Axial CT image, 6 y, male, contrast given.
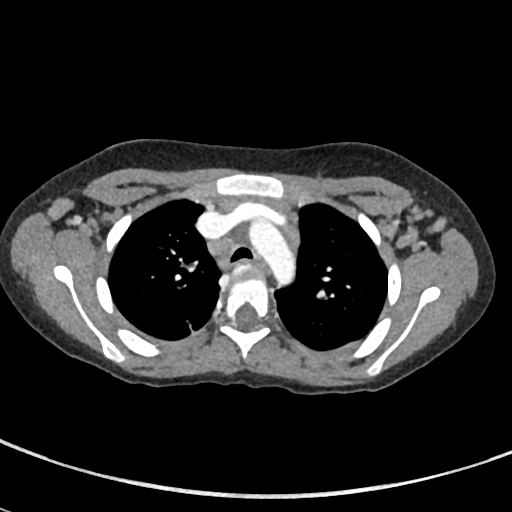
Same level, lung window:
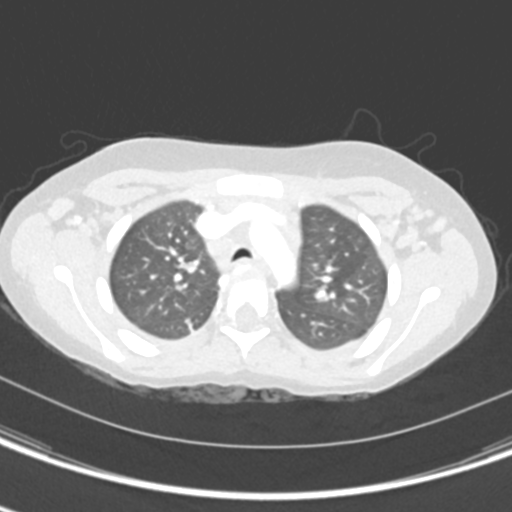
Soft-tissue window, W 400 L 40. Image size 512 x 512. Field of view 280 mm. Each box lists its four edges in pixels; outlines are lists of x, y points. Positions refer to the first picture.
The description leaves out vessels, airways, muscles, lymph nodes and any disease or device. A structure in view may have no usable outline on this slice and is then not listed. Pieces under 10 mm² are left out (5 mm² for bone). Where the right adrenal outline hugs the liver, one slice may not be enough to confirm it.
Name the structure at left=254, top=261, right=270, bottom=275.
Esophagus.
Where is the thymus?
Outline (242, 197) (265, 198) (284, 202) (296, 215) (297, 229) (299, 235) (297, 249) (294, 250) (291, 247) (286, 236) (284, 224) (287, 218) (273, 208) (260, 202) (243, 201) (230, 212) (228, 212) (220, 204) (224, 200).
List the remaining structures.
- Right lung: outline (183, 200) (201, 208) (192, 225) (218, 272) (217, 298) (201, 326) (194, 328) (187, 318) (185, 323) (189, 332) (176, 339) (167, 339) (141, 329) (120, 310) (110, 288) (110, 266) (120, 241) (138, 219) (167, 204) with a hole (171, 246) (185, 261) (199, 259) (198, 268) (191, 274) (178, 268) (177, 257) (167, 250)
- Spinal canal: outline (244, 304) (250, 305) (257, 314) (257, 323) (253, 329) (248, 331) (239, 328) (235, 317) (237, 310)
- Left lung: outline (312, 202) (329, 204) (354, 219) (374, 243) (387, 268) (386, 300) (374, 326) (362, 339) (326, 352) (310, 349) (286, 331) (274, 298) (274, 292) (294, 276) (299, 242) (298, 214) (304, 205)
- Skeleton: outline (59, 265) (66, 267) (72, 275) (73, 290) (85, 315) (92, 325) (123, 356) (122, 360) (118, 361) (110, 358) (104, 353) (100, 339) (82, 316) (74, 301) (69, 287) (55, 276) (54, 268); outline (98, 278) (102, 278) (107, 284) (112, 304) (111, 312) (106, 311) (99, 302) (96, 289) (96, 282); outline (125, 216) (129, 216) (131, 220) (119, 239) (111, 249) (108, 250) (108, 234) (114, 225); outline (120, 330) (127, 330) (135, 334) (151, 344) (157, 350) (157, 353) (151, 356) (145, 356) (130, 349) (119, 336) (118, 332); outline (235, 175) (251, 175) (273, 178) (279, 181) (281, 184) (281, 195) (279, 197) (276, 197) (271, 195) (261, 195) (258, 193) (220, 193) (218, 191) (217, 186) (218, 180); outline (223, 326) (227, 326) (238, 332) (245, 334) (257, 332) (263, 328) (268, 328) (269, 331) (263, 337) (251, 345) (244, 357) (240, 346) (221, 330); outline (249, 280) (259, 280) (265, 287) (267, 294) (265, 314) (262, 316) (259, 315) (255, 307) (249, 301) (246, 300) (235, 310) (232, 316) (228, 315) (228, 298) (232, 293) (233, 287) (238, 283) (243, 283); outline (386, 318) (389, 319) (390, 324) (386, 334) (377, 347) (366, 355) (360, 357) (355, 356) (355, 353) (373, 329) (382, 320); left=358, top=214, right=380, bottom=244; outline (430, 287) (438, 288) (440, 292) (439, 295) (434, 300) (429, 301) (422, 306) (417, 313) (405, 337) (386, 356) (381, 364) (380, 369) (376, 373) (370, 374) (368, 372) (370, 367) (396, 342) (404, 332) (418, 308) (422, 293); outline (393, 265) (397, 267) (400, 274) (400, 291) (397, 299) (391, 304) (388, 297) (389, 270)
- Outer skin contour: outline (148, 138) (262, 148) (360, 142) (391, 150) (440, 179) (468, 206) (485, 236) (493, 259) (495, 279) (491, 299) (479, 320) (453, 346) (403, 379) (374, 391) (308, 395) (276, 388) (220, 384) (160, 387) (114, 377) (64, 353) (47, 341) (1, 292) (0, 231) (1, 224) (13, 210) (56, 174) (114, 144)